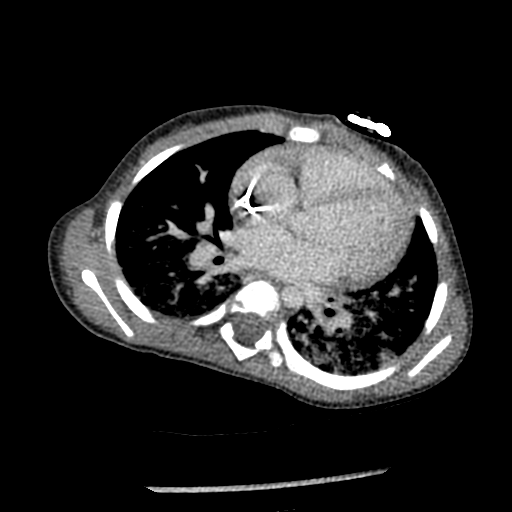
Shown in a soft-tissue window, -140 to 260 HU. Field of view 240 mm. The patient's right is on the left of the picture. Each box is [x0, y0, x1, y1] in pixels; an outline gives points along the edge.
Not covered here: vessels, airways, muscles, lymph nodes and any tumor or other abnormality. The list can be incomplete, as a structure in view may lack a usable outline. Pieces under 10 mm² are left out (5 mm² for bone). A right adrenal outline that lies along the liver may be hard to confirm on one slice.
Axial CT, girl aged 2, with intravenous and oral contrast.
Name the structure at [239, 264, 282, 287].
Esophagus.
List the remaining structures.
- Vertebral canal: [234, 314, 266, 344]
- Right lung: outline 247,128 272,132 282,141 254,156 239,170 231,192 233,224 220,235 219,245 210,243 201,248 201,254 206,258 223,257 225,268 236,279 237,288 218,306 198,317 173,319 159,315 133,292 115,258 114,237 122,202 134,185 182,148 220,133
- Left lung: outline 417,219 433,245 439,274 420,336 402,354 387,358 375,369 356,374 323,369 310,339 311,333 317,327 332,333 350,325 352,318 346,307 349,294 373,283 394,266
- Heart: outline 290,144 321,145 352,154 378,171 408,202 411,226 407,242 395,264 378,280 360,287 291,281 254,267 242,256 230,216 234,176 256,153
- Bone: outline 85,269 88,269 93,272 103,294 114,311 131,330 132,335 128,336 125,333 102,299 93,289 84,282 81,274 82,271; [105, 203, 120, 249]; outline 118,281 124,283 145,307 153,321 149,322 143,320 129,308 118,291 116,284; outline 173,147 178,148 137,181 134,181 136,174 150,159 160,152; [196, 305, 225, 324]; outline 227,323 231,326 233,331 231,337 232,339 240,346 250,350 256,349 257,348 255,346 255,343 267,331 270,333 271,336 271,345 268,349 259,349 250,356 243,359 238,359 233,350 222,336 220,331 220,329; [232, 280, 277, 315]; [271, 353, 281, 366]; outline 282,322 285,325 287,338 295,351 307,362 323,372 341,376 358,376 378,372 382,369 393,369 383,379 360,388 336,389 318,383 291,370 287,365 285,354 277,340 277,331; [290, 127, 318, 141]; [377, 163, 393, 178]; outline 448,335 450,336 450,341 448,344 416,374 410,376 408,373 436,344; [420, 208, 437, 241]; outline 442,284 445,284 446,286 446,300 438,320 435,325 428,331 426,322 431,312 435,293 438,287
- Body surface (skin): outline 239,104 341,116 348,128 360,133 368,132 399,146 428,174 451,222 472,305 472,330 467,350 457,367 441,382 418,395 391,403 355,409 315,407 253,381 108,341 89,331 64,306 52,283 47,255 51,232 60,218 90,197 127,152 154,128 193,110